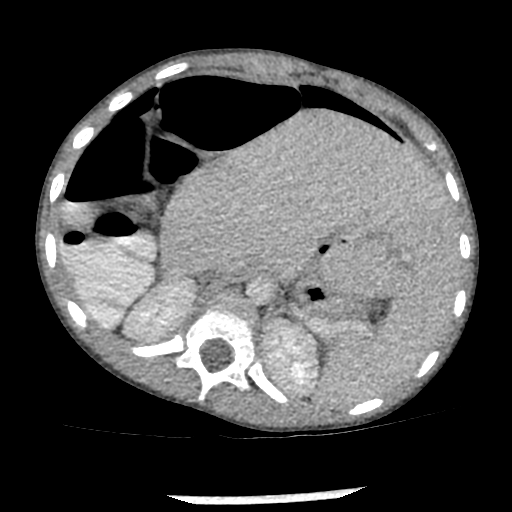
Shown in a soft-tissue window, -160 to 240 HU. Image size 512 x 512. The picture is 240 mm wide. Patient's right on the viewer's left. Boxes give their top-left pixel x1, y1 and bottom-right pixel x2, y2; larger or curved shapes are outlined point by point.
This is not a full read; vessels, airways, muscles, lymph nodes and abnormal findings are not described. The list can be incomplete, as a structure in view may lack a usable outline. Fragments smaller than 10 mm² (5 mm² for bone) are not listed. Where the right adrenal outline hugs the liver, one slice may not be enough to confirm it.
Axial CT image, boy, 5 years old, with intravenous contrast.
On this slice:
- Large bowel: outline [193, 73, 224, 73, 290, 84, 300, 90, 302, 104, 289, 118, 204, 161, 168, 189, 153, 228, 158, 254, 153, 263, 154, 280, 127, 308, 121, 323, 107, 328, 84, 307, 62, 262, 59, 211, 68, 176, 88, 142, 124, 105, 166, 80]
- Right kidney: outline [179, 277, 192, 279, 197, 287, 191, 305, 179, 325, 168, 335, 155, 341, 146, 342, 126, 337, 122, 333, 122, 325, 139, 299, 161, 282]
- Liver: outline [311, 109, 348, 116, 391, 139, 430, 167, 453, 200, 459, 236, 456, 288, 443, 327, 419, 360, 421, 323, 416, 308, 408, 299, 340, 293, 324, 282, 319, 265, 334, 243, 333, 234, 317, 240, 303, 268, 285, 283, 263, 261, 234, 270, 206, 269, 162, 277, 162, 219, 168, 202, 182, 181, 209, 162, 253, 142, 300, 112]
- Right adrenal: x1=198 y1=273 x2=211 y2=292
- Vertebral canal: x1=201 y1=339 x2=233 y2=370
- Left kidney: outline [274, 318, 285, 318, 297, 324, 313, 338, 316, 344, 317, 374, 310, 393, 305, 397, 283, 390, 275, 382, 266, 365, 263, 351, 264, 331, 267, 323]
- Left adrenal: x1=273 y1=299 x2=295 y2=317
- Stomach: x1=294 y1=279 x2=370 y2=319
- Spleen: outline [396, 299, 407, 301, 419, 321, 420, 348, 410, 372, 391, 389, 364, 401, 337, 406, 315, 402, 312, 395, 329, 348, 370, 348, 386, 318, 390, 303]
- Pancreas: x1=323 y1=329 x2=373 y2=349
- Bone: x1=45 y1=234 x2=56 y2=267; x1=50 y1=173 x2=64 y2=201; x1=68 y1=301 x2=86 y2=326; x1=73 y1=127 x2=93 y2=148; x1=109 y1=92 x2=131 y2=110; outline [176, 335, 179, 335, 183, 342, 183, 348, 179, 351, 172, 351, 169, 353, 158, 354, 148, 357, 139, 356, 135, 354, 133, 351, 133, 348, 136, 347, 155, 345, 169, 341]; x1=156 y1=63 x2=186 y2=78; outline [208, 311, 227, 316, 232, 315, 246, 323, 253, 346, 253, 359, 243, 371, 248, 386, 246, 388, 241, 388, 230, 381, 220, 381, 211, 386, 200, 399, 202, 382, 199, 374, 192, 367, 179, 367, 175, 361, 188, 348, 186, 335, 191, 327] with a hole [218, 336, 226, 339, 234, 348, 235, 358, 225, 369, 209, 373, 201, 362, 198, 350, 204, 340]; outline [257, 362, 260, 364, 261, 369, 267, 380, 286, 398, 284, 402, 279, 402, 267, 394, 248, 373, 250, 368]; x1=349 y1=398 x2=382 y2=414; x1=417 y1=351 x2=438 y2=376; x1=427 y1=143 x2=435 y2=149; x1=446 y1=173 x2=459 y2=200; x1=454 y1=290 x2=465 y2=315; x1=460 y1=234 x2=470 y2=258
- Body surface (skin): outline [218, 48, 281, 52, 370, 80, 424, 113, 443, 134, 455, 155, 477, 228, 479, 258, 473, 302, 461, 336, 442, 367, 410, 400, 382, 418, 353, 427, 321, 431, 267, 432, 235, 425, 143, 391, 109, 372, 72, 338, 48, 299, 36, 258, 36, 218, 46, 176, 64, 139, 103, 98, 140, 72, 179, 54]